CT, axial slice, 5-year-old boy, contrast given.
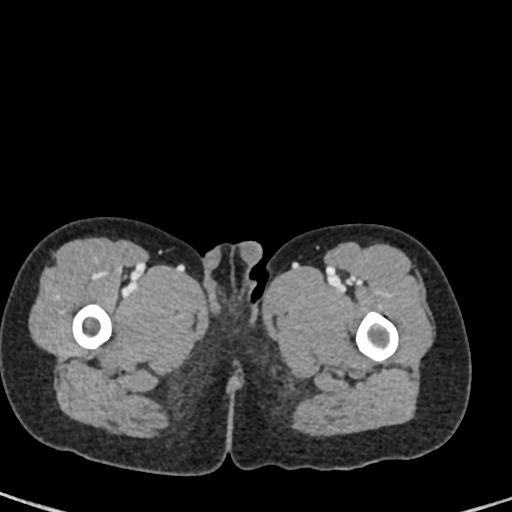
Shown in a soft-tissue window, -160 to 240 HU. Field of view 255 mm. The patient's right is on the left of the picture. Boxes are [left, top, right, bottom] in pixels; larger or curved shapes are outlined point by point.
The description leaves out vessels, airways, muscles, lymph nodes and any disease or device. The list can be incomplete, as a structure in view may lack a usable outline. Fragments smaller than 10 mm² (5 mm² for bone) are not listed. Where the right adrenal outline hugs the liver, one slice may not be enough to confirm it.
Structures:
- Gonads: [205, 246, 220, 268]; [239, 241, 262, 266]
- Bone: [72, 304, 111, 348]; [356, 311, 398, 360]
- Body surface (skin): outline 92,217 120,217 144,222 196,248 255,239 262,249 270,251 305,232 352,223 384,225 405,232 420,242 441,267 465,325 471,358 471,384 459,425 443,444 423,456 348,471 279,467 249,469 225,465 202,475 165,478 102,467 44,446 24,428 1,393 1,306 23,262 44,237 65,224